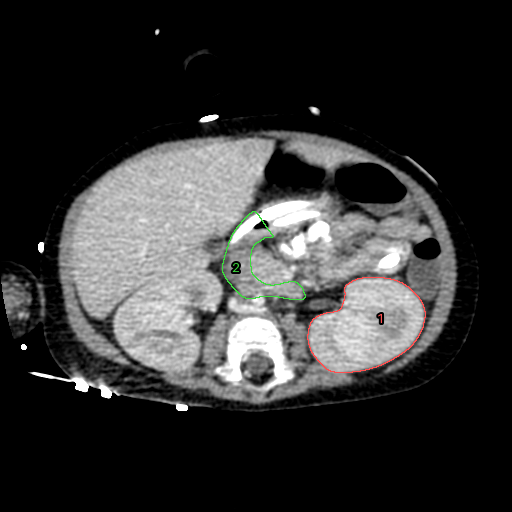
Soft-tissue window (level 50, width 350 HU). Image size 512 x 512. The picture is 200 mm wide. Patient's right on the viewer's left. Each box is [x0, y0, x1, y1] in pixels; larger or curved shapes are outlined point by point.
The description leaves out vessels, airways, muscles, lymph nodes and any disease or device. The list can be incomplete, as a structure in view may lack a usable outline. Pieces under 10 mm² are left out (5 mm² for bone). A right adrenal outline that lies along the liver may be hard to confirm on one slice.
CT, axial slice, female, younger than 2 years, contrast-enhanced.
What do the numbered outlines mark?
1: left kidney
2: duodenum
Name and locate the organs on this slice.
[{"structure": "liver", "location": ["outline 240,138 267,138 275,142 251,199 237,222 224,235 214,231 202,238 199,249 209,263 153,277 124,295 102,319 92,318 77,295 70,256 76,221 93,189 115,169 145,156", "outline 290,140 332,146 369,159 361,161 348,161 332,165 318,165 285,147 284,144"], "area": "33.9 cm²"},
{"structure": "gallbladder", "location": ["[202, 233, 225, 259]"]},
{"structure": "stomach", "location": ["[258, 191, 337, 235]"], "area": "3.6 cm²"},
{"structure": "pancreas", "location": ["[252, 245, 285, 283]"], "area": "1.4 cm²"},
{"structure": "duodenum", "location": ["outline 252,211 259,215 273,235 272,237 265,237 253,246 250,255 252,273 266,284 297,282 305,294 303,299 277,296 245,298 225,278 222,272 222,263 230,237 241,221"], "area": "4.7 cm²"},
{"structure": "small intestine", "location": ["outline 349,210 360,211 378,222 397,214 418,218 432,229 432,233 411,245 404,267 396,274 358,275 330,289 318,286 295,263 282,260 268,243 273,238 287,236"], "area": "12.0 cm²"},
{"structure": "large intestine", "location": ["outline 278,146 322,167 364,161 381,164 407,185 421,215 407,216 400,211 373,215 327,189 281,195 250,207 260,176", "[406, 236, 442, 299]"], "area": "12.1 cm²"},
{"structure": "right kidney", "location": ["outline 193,268 210,270 222,287 221,298 215,306 190,308 195,321 190,329 197,335 201,346 199,357 191,367 181,371 149,367 129,355 116,341 112,331 114,312 127,296 148,282"], "area": "11.7 cm²"},
{"structure": "left kidney", "location": ["outline 362,277 390,278 408,286 423,304 423,327 408,349 381,365 352,372 330,371 310,350 307,339 310,322 320,314 338,310 344,299 345,285"], "area": "12.5 cm²"},
{"structure": "bones", "location": ["outline 247,318 267,320 275,327 279,335 284,363 291,374 286,380 277,383 274,382 274,362 264,350 259,348 251,348 241,357 239,363 240,377 238,380 231,381 220,372 220,369 228,362 230,332 239,322"]},
{"structure": "skin surface", "location": ["outline 286,112 322,114 371,136 424,169 459,214 477,258 478,296 463,345 438,375 407,391 348,403 262,412 185,408 79,387 62,374 38,339 20,332 11,324 1,308 5,304 1,264 23,263 35,256 59,200 97,160 132,136 161,124 208,116"]}]